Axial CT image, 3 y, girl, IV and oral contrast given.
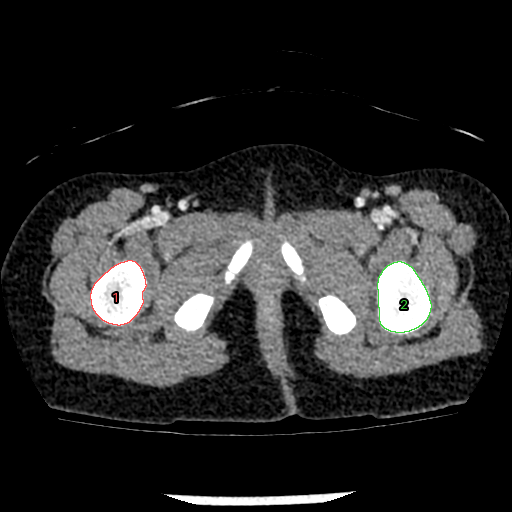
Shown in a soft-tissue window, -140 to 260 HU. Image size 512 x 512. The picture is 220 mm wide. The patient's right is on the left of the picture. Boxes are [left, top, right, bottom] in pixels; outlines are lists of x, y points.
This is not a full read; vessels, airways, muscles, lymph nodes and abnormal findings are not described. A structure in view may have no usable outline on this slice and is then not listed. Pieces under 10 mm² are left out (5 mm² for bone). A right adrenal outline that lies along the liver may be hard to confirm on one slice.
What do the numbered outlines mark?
1: right proximal femur
2: left proximal femur
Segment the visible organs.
The right proximal femur is at outline 127,260 135,261 143,272 146,284 142,292 143,303 137,314 129,322 120,325 108,323 102,320 93,310 90,299 91,289 94,283 111,267. Left proximal femur at outline 397,261 404,262 413,268 424,285 431,303 427,319 418,327 404,332 390,331 384,328 379,321 378,277 387,265. The other bones are at [174, 293, 213, 330]; [225, 241, 252, 283]; [281, 242, 303, 275]; [318, 295, 356, 334]. The skin surface is at outline 264,144 304,146 349,168 368,173 430,167 452,169 475,178 498,198 510,213 511,272 507,298 510,304 489,358 471,391 452,406 416,415 287,419 264,424 149,425 77,415 52,405 34,382 1,303 4,299 1,256 35,204 55,186 82,174 184,170.